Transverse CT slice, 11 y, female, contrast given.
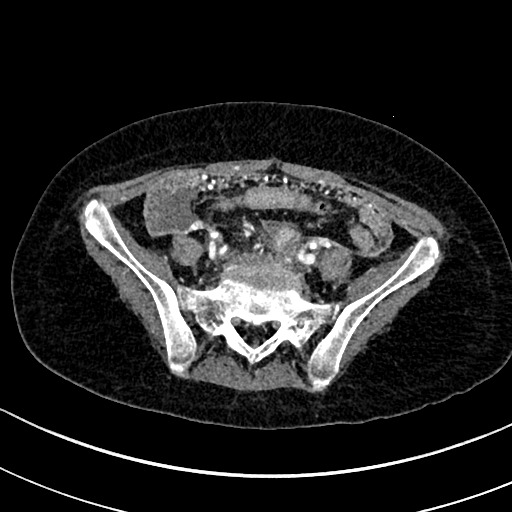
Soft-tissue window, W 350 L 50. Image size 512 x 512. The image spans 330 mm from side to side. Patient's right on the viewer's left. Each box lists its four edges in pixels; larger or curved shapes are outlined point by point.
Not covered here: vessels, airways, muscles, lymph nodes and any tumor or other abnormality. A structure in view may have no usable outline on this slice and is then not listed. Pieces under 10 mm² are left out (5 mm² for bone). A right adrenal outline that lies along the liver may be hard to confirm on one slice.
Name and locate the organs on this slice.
[{"structure": "large intestine", "location": ["outline (255, 186) (281, 187) (296, 190) (317, 200) (327, 202) (333, 208) (325, 214) (317, 214) (292, 208) (252, 209) (240, 206) (228, 211) (216, 211) (213, 209) (212, 205) (215, 202) (241, 196) (248, 189)", "left=350, top=224, right=374, bottom=252"], "area": "10.4 cm²"},
{"structure": "uterus and cervix", "location": ["left=261, top=221, right=300, bottom=253"], "area": "4.3 cm²"},
{"structure": "bones", "location": ["outline (94, 200) (104, 206) (133, 257) (174, 293) (178, 286) (204, 292) (230, 280) (261, 292) (294, 290) (301, 299) (314, 305) (334, 302) (341, 313) (346, 306) (371, 293) (394, 275) (420, 238) (428, 236) (433, 239) (438, 254) (426, 270) (385, 295) (362, 318) (343, 350) (339, 372) (322, 387) (315, 387) (308, 380) (307, 368) (318, 345) (333, 328) (335, 319) (321, 322) (300, 347) (284, 339) (271, 352) (252, 363) (231, 347) (223, 334) (210, 335) (194, 322) (193, 314) (180, 300) (179, 313) (196, 347) (190, 363) (176, 372) (165, 361) (168, 350) (166, 338) (151, 292) (137, 274) (86, 227) (88, 218) (85, 210) with a hole (233, 316) (254, 324) (276, 319) (281, 325) (270, 338) (252, 347) (230, 323)"]},
{"structure": "skin surface", "location": ["outline (247, 101) (309, 104) (350, 112) (409, 136) (455, 170) (481, 199) (510, 250) (510, 361) (466, 393) (410, 415) (355, 425) (281, 430) (207, 425) (127, 407) (66, 381) (38, 361) (18, 330) (10, 278) (22, 234) (55, 175) (89, 145) (138, 120) (206, 104)"]}]